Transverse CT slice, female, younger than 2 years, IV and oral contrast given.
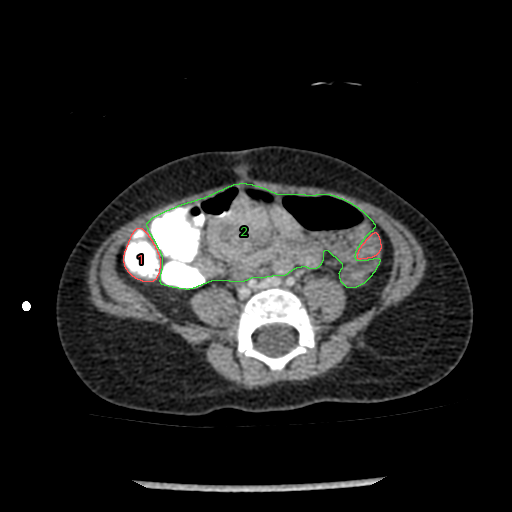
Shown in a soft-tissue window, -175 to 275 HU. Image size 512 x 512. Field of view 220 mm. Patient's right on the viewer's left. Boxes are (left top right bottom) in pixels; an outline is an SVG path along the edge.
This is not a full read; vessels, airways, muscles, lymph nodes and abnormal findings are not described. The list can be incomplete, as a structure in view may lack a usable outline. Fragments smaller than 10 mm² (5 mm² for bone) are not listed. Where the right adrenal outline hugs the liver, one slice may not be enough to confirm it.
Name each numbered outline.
1: large intestine
2: small intestine
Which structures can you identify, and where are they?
| Label | Position |
|---|---|
| Large intestine | (123 228 160 281); (357 232 381 259) |
| Small intestine | outline M239 183L259 186L277 194H330L352 203L375 224L354 256L357 260L379 258L375 271L364 283L346 287L338 273L342 264L325 250L318 267H297L285 275L252 277L244 281L212 280L189 289L161 284L162 256L146 223L166 210Z |
| Skeleton | outline M275 288L287 291L299 300L300 306L305 310L312 327L314 342L313 347L305 346V352L292 357L281 369H272L264 361L247 356L238 350V328L244 308L256 294Z with a hole M271 322H286L293 325L300 333V344L280 358H269L252 348L250 335L253 330L262 324Z |
| Outer skin contour | outline M264 146L310 150L344 161L392 190L436 227L455 253L471 295V331L460 359L445 376L425 389L378 403H323L276 412L221 411L200 416H176L136 411L106 401L78 376L66 356L58 332L57 292L75 245L117 195L159 166L201 152Z |